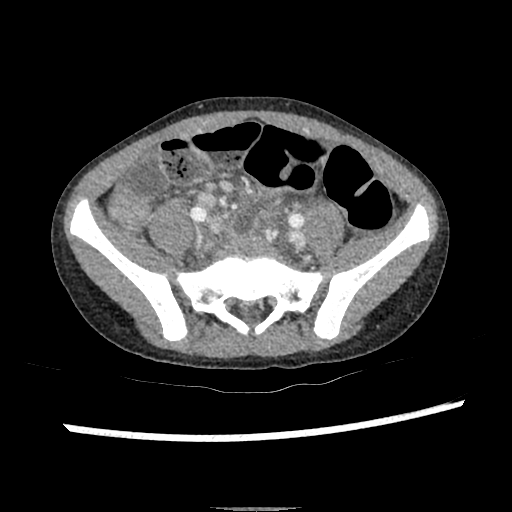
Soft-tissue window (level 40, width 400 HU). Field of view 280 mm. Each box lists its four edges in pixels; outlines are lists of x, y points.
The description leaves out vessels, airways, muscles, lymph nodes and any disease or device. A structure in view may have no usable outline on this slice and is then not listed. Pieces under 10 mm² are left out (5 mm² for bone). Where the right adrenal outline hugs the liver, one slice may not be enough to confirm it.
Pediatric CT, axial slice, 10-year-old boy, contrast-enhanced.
Anatomy:
- Small intestine: outline (242, 121) (255, 121) (260, 125) (258, 136) (239, 163) (245, 193) (249, 196) (253, 193) (251, 185) (254, 183) (267, 194) (314, 192) (316, 195) (312, 206) (296, 200) (283, 208) (288, 217) (287, 227) (269, 227) (263, 237) (218, 239) (232, 210) (238, 207) (236, 200) (226, 202) (234, 190) (232, 172) (211, 175) (193, 187) (171, 191) (154, 200) (118, 181) (140, 156) (161, 142)
- Large intestine: left=107, top=184, right=151, bottom=230; outline (265, 123) (313, 138) (329, 150) (336, 145) (355, 147) (391, 193) (395, 208) (392, 223) (380, 232) (367, 235) (350, 229) (346, 218) (327, 197) (322, 186) (321, 174) (329, 151) (308, 191) (267, 192) (260, 188) (244, 170) (243, 162)
- Bones: outline (84, 199) (88, 202) (96, 225) (122, 255) (148, 271) (165, 276) (184, 319) (186, 334) (182, 338) (169, 340) (164, 337) (161, 322) (141, 290) (99, 250) (70, 232) (75, 208); outline (228, 257) (245, 261) (263, 257) (273, 259) (299, 272) (319, 273) (322, 278) (309, 305) (302, 312) (285, 310) (258, 334) (255, 327) (273, 311) (276, 298) (271, 295) (254, 300) (234, 296) (226, 298) (223, 301) (226, 310) (248, 327) (247, 332) (242, 333) (213, 312) (197, 311) (177, 280) (181, 273) (200, 272); outline (418, 204) (424, 208) (428, 217) (428, 238) (410, 245) (383, 265) (354, 294) (341, 319) (337, 335) (330, 339) (320, 337) (314, 331) (315, 321) (327, 295) (332, 277) (366, 262) (383, 250) (405, 227)
- Skin surface: outline (229, 96) (283, 97) (322, 108) (400, 154) (432, 183) (447, 215) (445, 264) (429, 304) (398, 338) (367, 355) (345, 361) (299, 368) (203, 369) (155, 361) (126, 351) (98, 333) (78, 311) (60, 280) (52, 253) (54, 212) (68, 183) (95, 157) (162, 116) (193, 102)